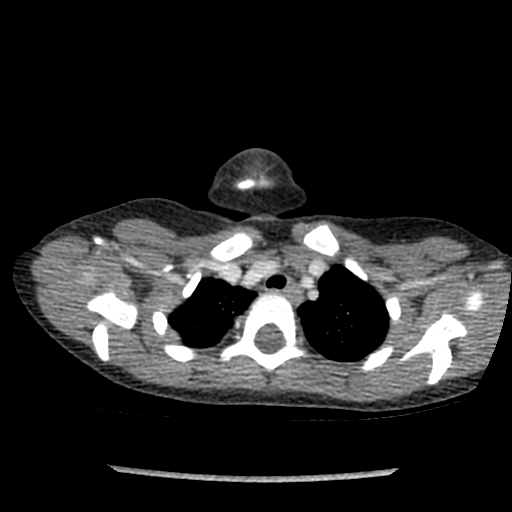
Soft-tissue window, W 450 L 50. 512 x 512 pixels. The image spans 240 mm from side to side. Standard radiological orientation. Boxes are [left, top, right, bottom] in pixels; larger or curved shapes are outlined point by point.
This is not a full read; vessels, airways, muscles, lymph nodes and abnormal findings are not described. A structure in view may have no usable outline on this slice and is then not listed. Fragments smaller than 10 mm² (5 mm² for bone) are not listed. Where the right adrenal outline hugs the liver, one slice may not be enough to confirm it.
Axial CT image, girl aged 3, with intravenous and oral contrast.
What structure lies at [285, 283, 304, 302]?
Esophagus.
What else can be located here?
- Spinal canal: [254, 323, 286, 352]
- Right lung: outline 206,278 221,280 231,286 239,286 255,295 247,307 233,318 231,325 216,343 206,347 193,347 183,341 179,332 170,324 169,317
- Left lung: outline 335,265 342,266 369,285 381,298 388,316 388,326 382,341 353,361 330,359 316,350 308,341 298,314 298,308 303,303 315,301 319,297 318,282
- Bones: outline 110,292 112,292 118,299 128,305 132,305 135,308 135,321 131,327 127,328 119,325 109,320 97,311 93,311 87,307 88,303 95,297; [92, 323, 108, 360]; [153, 312, 166, 334]; [166, 345, 192, 361]; [182, 272, 201, 297]; [212, 233, 251, 261]; outline 270,295 281,296 289,303 295,326 295,341 292,345 301,354 297,357 291,357 273,368 267,368 245,354 232,355 226,360 223,359 221,354 224,350 236,344 242,338 245,322 252,310 252,306 263,296 with a hole 269,322 273,322 279,327 287,343 285,347 273,354 262,353 253,344 258,328; [304, 225, 338, 255]; [345, 259, 367, 279]; [363, 347, 391, 370]; [386, 298, 400, 320]; outline 443,314 448,314 457,320 464,327 466,333 463,336 452,337 448,340 447,346 451,354 450,366 436,382 428,383 433,363 433,355 428,350 416,353 405,359 402,358 419,343 429,327 439,320; [468, 293, 481, 309]
- Skin surface: outline 251,149 266,150 279,157 297,181 308,206 317,212 354,217 435,218 464,228 510,254 510,303 489,359 469,390 437,403 379,412 182,402 135,391 104,377 63,348 32,317 17,292 14,268 23,253 48,233 81,216 131,200 163,198 191,206 200,205 208,197 212,181 223,164